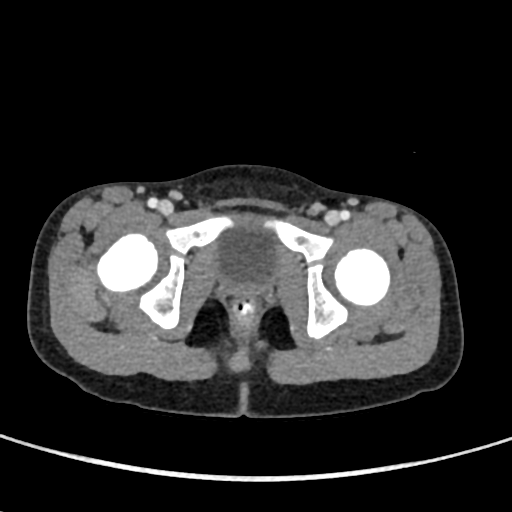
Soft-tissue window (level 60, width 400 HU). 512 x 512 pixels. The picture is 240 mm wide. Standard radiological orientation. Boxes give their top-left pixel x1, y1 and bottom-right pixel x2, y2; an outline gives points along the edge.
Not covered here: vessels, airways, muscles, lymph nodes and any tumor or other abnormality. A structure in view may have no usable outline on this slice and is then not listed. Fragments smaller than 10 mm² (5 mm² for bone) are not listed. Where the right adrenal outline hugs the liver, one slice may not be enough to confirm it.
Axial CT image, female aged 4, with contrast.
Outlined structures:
Urinary bladder: outline [233, 227, 261, 228, 270, 232, 277, 239, 279, 246, 278, 268, 274, 277, 266, 285, 261, 287, 240, 285, 228, 280, 219, 271, 216, 263, 217, 241, 223, 232]. Rectum: x1=232 y1=294 x2=259 y2=329. The right proximal femur is at outline [133, 234, 145, 237, 153, 246, 157, 260, 155, 270, 144, 283, 136, 287, 126, 290, 109, 289, 98, 277, 98, 263, 115, 242, 120, 238]. Left proximal femur: x1=335 y1=249 x2=389 y2=305. Other bones: outline [172, 255, 183, 259, 184, 273, 179, 300, 179, 317, 178, 322, 174, 327, 163, 328, 153, 321, 139, 304, 140, 298, 155, 287, 169, 273, 171, 265, 170, 256]; outline [218, 217, 228, 218, 231, 221, 231, 224, 223, 228, 210, 242, 202, 246, 192, 245, 185, 253, 182, 253, 174, 248, 166, 235, 166, 232, 168, 230, 190, 226, 210, 218]; outline [274, 221, 285, 222, 308, 233, 325, 238, 330, 238, 332, 240, 331, 245, 323, 257, 308, 262, 302, 252, 290, 249, 281, 240, 276, 229, 273, 226, 266, 224, 268, 222]; outline [317, 264, 322, 266, 321, 280, 323, 286, 347, 311, 346, 320, 320, 338, 311, 337, 307, 332, 309, 308, 307, 288, 308, 268]. The outer skin contour is at outline [231, 164, 280, 168, 329, 188, 397, 202, 426, 218, 444, 240, 457, 280, 463, 349, 452, 376, 440, 387, 405, 403, 356, 415, 302, 421, 217, 421, 159, 415, 108, 403, 77, 387, 46, 365, 30, 341, 27, 298, 34, 247, 45, 221, 56, 206, 70, 195, 99, 184, 168, 180].